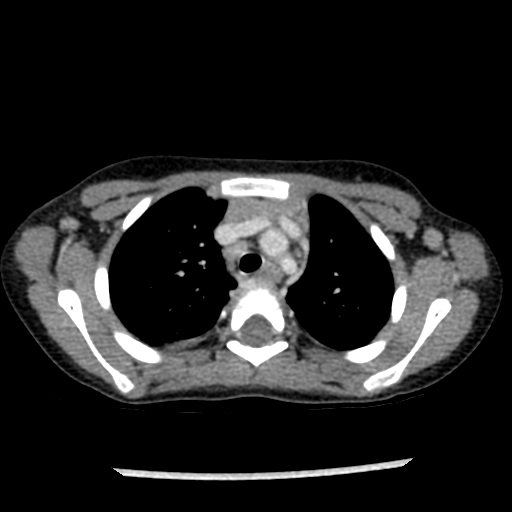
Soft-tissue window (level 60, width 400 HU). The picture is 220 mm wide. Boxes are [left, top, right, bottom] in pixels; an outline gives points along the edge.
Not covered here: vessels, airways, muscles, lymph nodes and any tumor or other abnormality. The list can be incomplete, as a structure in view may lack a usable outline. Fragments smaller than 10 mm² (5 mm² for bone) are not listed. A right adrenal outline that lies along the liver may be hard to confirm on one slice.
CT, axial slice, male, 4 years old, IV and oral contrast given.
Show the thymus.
Outline 239,198 249,198 262,201 291,201 296,202 299,205 299,209 295,215 265,214 225,222 223,220 227,212 228,203 233,199.
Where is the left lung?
Outline 319,196 333,200 352,216 384,258 391,275 392,293 387,318 368,341 357,347 337,348 319,340 301,323 287,300 290,288 308,266 312,235 310,207 312,200.
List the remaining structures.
Vertebral canal: outline 255,314 260,314 266,318 271,324 272,328 269,340 259,347 252,347 247,345 242,338 242,325 247,319
Right lung: outline 185,188 197,188 213,201 224,202 223,213 211,232 219,246 225,272 235,285 227,292 226,302 208,329 192,337 151,343 132,332 116,313 110,295 110,264 125,233 153,205; [241, 259, 246, 269]
Esophagus: [258, 262, 282, 282]
Bone: outline 66,289 75,292 80,299 85,327 94,347 109,365 121,374 123,374 130,381 133,387 129,390 123,391 118,387 112,375 102,365 92,351 78,327 67,312 58,303 59,292 61,290; [94, 267, 109, 308]; outline 116,332 124,333 152,349 159,356 159,360 156,362 145,362 135,358 118,343 114,336; [122, 197, 150, 228]; outline 236,178 263,178 286,182 289,185 287,189 287,197 282,199 264,195 224,194 222,192 221,183 225,180; outline 234,340 242,345 254,348 260,348 266,345 271,345 278,341 285,342 287,346 258,365 255,365 233,352 227,346 228,342; outline 260,287 267,289 275,297 278,307 281,310 284,322 282,329 278,331 262,314 253,313 243,322 238,329 233,330 231,327 232,313 240,299 248,292; [347, 340, 385, 363]; outline 439,298 446,299 449,302 451,306 449,311 439,321 431,333 417,349 408,361 398,379 388,385 379,385 369,390 367,389 364,386 364,382 366,380 378,372 386,370 397,364 411,351 423,329 427,312 431,303; [371, 225, 394, 259]; [392, 286, 406, 322]
Body surface (skin): outline 166,154 289,160 351,159 394,170 438,208 471,225 489,245 502,279 499,306 489,329 469,356 441,380 418,391 374,404 295,404 257,398 130,404 86,387 48,357 1,292 1,243 32,211 97,170 129,158